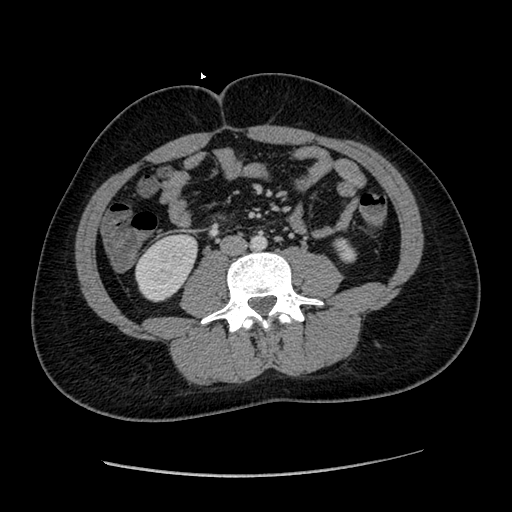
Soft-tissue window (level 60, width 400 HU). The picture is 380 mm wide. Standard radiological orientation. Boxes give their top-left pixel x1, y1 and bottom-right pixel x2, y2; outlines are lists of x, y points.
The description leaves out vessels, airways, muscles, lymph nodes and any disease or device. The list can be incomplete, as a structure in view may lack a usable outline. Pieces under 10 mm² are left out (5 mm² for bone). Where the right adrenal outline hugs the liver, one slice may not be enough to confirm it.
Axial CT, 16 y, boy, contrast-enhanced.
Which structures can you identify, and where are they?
Small intestine: outline [203, 150, 207, 151, 206, 156, 189, 170, 189, 174, 181, 187, 182, 197, 191, 216, 191, 224, 187, 227, 180, 227, 172, 221, 169, 205, 161, 200, 163, 191, 160, 188, 151, 195, 145, 197, 138, 193, 136, 186, 144, 175, 148, 173, 155, 174, 159, 165, 165, 164, 180, 170, 186, 159]; outline [225, 146, 229, 146, 233, 150, 237, 158, 243, 164, 250, 164, 256, 161, 262, 163, 267, 170, 267, 174, 261, 178, 247, 176, 239, 176, 233, 179, 228, 178, 213, 152, 214, 149]; outline [308, 145, 327, 149, 334, 160, 340, 158, 352, 160, 366, 176, 366, 181, 356, 193, 357, 202, 349, 224, 337, 233, 320, 238, 314, 237, 313, 232, 334, 225, 341, 218, 347, 201, 338, 194, 338, 188, 342, 182, 339, 174, 334, 169, 330, 169, 307, 192, 304, 205, 307, 231, 305, 235, 299, 235, 295, 231, 290, 222, 291, 215, 296, 209, 299, 192, 295, 183, 308, 173, 316, 160, 299, 159, 294, 157, 292, 153, 296, 149]
Large intestine: outline [114, 198, 124, 198, 130, 201, 136, 209, 150, 208, 158, 214, 160, 220, 155, 232, 143, 242, 132, 266, 123, 273, 118, 273, 112, 267, 100, 235, 104, 213, 110, 201]; outline [376, 190, 381, 190, 387, 195, 387, 206, 381, 228, 374, 230, 370, 229, 360, 212, 359, 199, 360, 195, 363, 192]
Right kidney: outline [176, 234, 184, 234, 195, 240, 197, 245, 195, 258, 185, 279, 170, 296, 159, 301, 152, 300, 138, 286, 136, 266, 142, 256, 157, 241]
Left kidney: outline [337, 240, 343, 240, 349, 244, 355, 252, 355, 257, 353, 260, 347, 262, 339, 256, 334, 247, 334, 243]
Skeleton: outline [255, 253, 269, 253, 281, 257, 289, 267, 294, 292, 299, 296, 318, 300, 322, 304, 301, 303, 299, 305, 303, 316, 301, 321, 289, 314, 286, 315, 289, 321, 281, 321, 282, 312, 277, 311, 271, 315, 269, 313, 277, 300, 274, 295, 254, 296, 247, 303, 261, 319, 248, 316, 246, 318, 251, 320, 248, 327, 242, 325, 231, 331, 225, 317, 212, 319, 203, 324, 201, 321, 204, 318, 224, 308, 230, 300, 228, 271, 232, 264, 244, 256]; x1=263 y1=321 x2=267 y2=327
Outer skin contour: outline [266, 72, 309, 78, 345, 95, 411, 149, 439, 179, 463, 221, 479, 271, 479, 310, 467, 342, 453, 361, 429, 380, 399, 393, 371, 399, 333, 403, 273, 401, 176, 421, 126, 421, 79, 406, 59, 391, 44, 372, 32, 338, 31, 313, 34, 283, 46, 233, 80, 163, 104, 128, 126, 107, 147, 94, 172, 86, 219, 90, 239, 78]